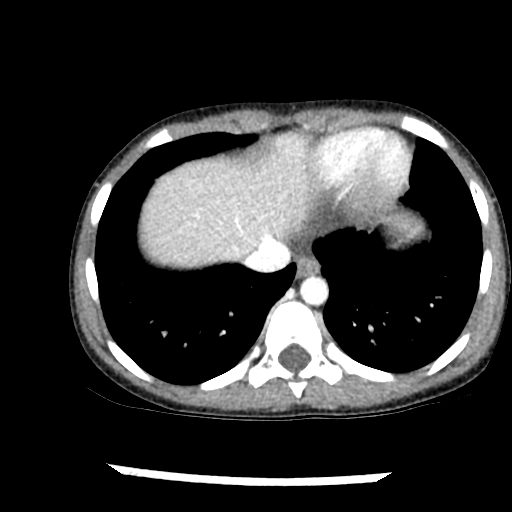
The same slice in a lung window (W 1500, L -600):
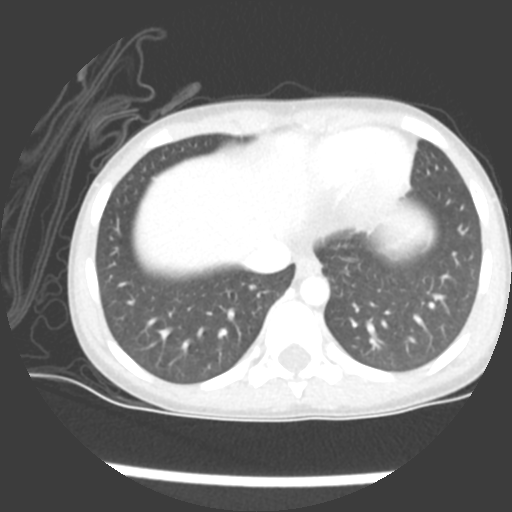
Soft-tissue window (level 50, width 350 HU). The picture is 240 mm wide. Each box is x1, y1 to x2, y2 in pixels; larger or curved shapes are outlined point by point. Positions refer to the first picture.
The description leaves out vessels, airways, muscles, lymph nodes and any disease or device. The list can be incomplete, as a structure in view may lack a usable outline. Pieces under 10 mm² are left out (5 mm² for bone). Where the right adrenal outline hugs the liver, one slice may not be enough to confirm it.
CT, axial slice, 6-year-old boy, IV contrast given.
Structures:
[{"structure": "right lung", "location": ["outline [200, 134, 226, 134, 250, 139, 246, 143, 228, 143, 212, 153, 184, 159, 151, 179, 139, 202, 133, 226, 137, 259, 151, 272, 177, 278, 229, 266, 239, 266, 258, 274, 273, 274, 290, 265, 295, 270, 289, 286, 267, 310, 257, 336, 233, 365, 204, 381, 173, 383, 139, 365, 110, 332, 100, 300, 96, 241, 106, 203, 122, 177, 154, 148]"]},
{"structure": "liver", "location": ["outline [287, 130, 315, 133, 306, 152, 309, 175, 319, 192, 339, 209, 355, 218, 367, 220, 396, 204, 417, 215, 425, 224, 425, 232, 419, 237, 409, 238, 382, 221, 336, 221, 291, 231, 283, 239, 265, 235, 253, 251, 239, 260, 171, 267, 147, 258, 138, 240, 138, 225, 151, 187, 159, 177, 184, 162, 245, 150, 267, 136]"]},
{"structure": "spinal canal", "location": ["x1=279 y1=343 x2=310 y2=372"]},
{"structure": "esophagus", "location": ["x1=296 y1=254 x2=320 y2=276"]},
{"structure": "heart", "location": ["outline [364, 126, 394, 131, 410, 150, 409, 169, 401, 193, 372, 217, 359, 217, 332, 201, 317, 185, 309, 166, 310, 148, 320, 137]"]},
{"structure": "left lung", "location": ["outline [421, 138, 436, 146, 450, 160, 473, 201, 481, 231, 477, 290, 461, 330, 436, 357, 406, 371, 387, 371, 355, 359, 330, 332, 324, 320, 330, 284, 322, 272, 315, 246, 332, 235, 364, 236, 371, 239, 377, 251, 390, 260, 408, 258, 430, 247, 434, 241, 434, 224, 428, 214, 408, 198, 412, 189, 410, 174, 416, 143] with a hole [370, 319, 380, 346, 373, 349, 365, 326]"]},
{"structure": "bones", "location": ["x1=85 y1=259 x2=97 y2=299", "x1=91 y1=184 x2=110 y2=223", "outline [109, 342, 115, 344, 128, 356, 149, 379, 147, 380, 138, 377, 121, 364, 110, 350, 108, 345]", "x1=147 y1=130 x2=171 y2=146", "outline [256, 347, 259, 349, 259, 352, 257, 355, 252, 357, 248, 361, 247, 368, 241, 378, 220, 388, 211, 390, 202, 389, 201, 386, 203, 383, 229, 371, 248, 359]", "outline [291, 301, 304, 305, 316, 319, 321, 335, 322, 355, 332, 365, 339, 367, 341, 377, 332, 384, 316, 375, 301, 377, 299, 373, 311, 361, 311, 355, 303, 346, 292, 342, 285, 346, 277, 357, 278, 362, 291, 373, 291, 376, 287, 378, 275, 376, 254, 387, 249, 382, 249, 371, 266, 353, 265, 338, 270, 321, 269, 316, 281, 303]", "x1=289 y1=382 x2=306 y2=397", "outline [330, 343, 332, 343, 343, 354, 352, 360, 364, 366, 386, 372, 390, 374, 393, 379, 390, 381, 374, 381, 363, 378, 354, 373, 348, 373, 339, 363, 328, 356, 327, 347]", "outline [405, 117, 413, 118, 433, 128, 443, 138, 446, 146, 444, 147, 439, 145, 429, 139, 415, 134, 402, 127, 402, 122]", "outline [466, 334, 468, 334, 468, 340, 463, 349, 443, 367, 429, 374, 428, 372, 436, 360, 462, 336]", "x1=470 y1=181 x2=488 y2=223", "x1=480 y1=250 x2=492 y2=292"]},
{"structure": "skin surface", "location": ["outline [330, 98, 385, 100, 422, 112, 463, 145, 489, 182, 510, 232, 510, 302, 491, 353, 479, 373, 461, 387, 403, 411, 344, 419, 281, 421, 183, 415, 145, 401, 112, 381, 85, 351, 74, 326, 69, 298, 74, 234, 88, 194, 103, 170, 136, 136, 180, 112, 231, 102]"]}]